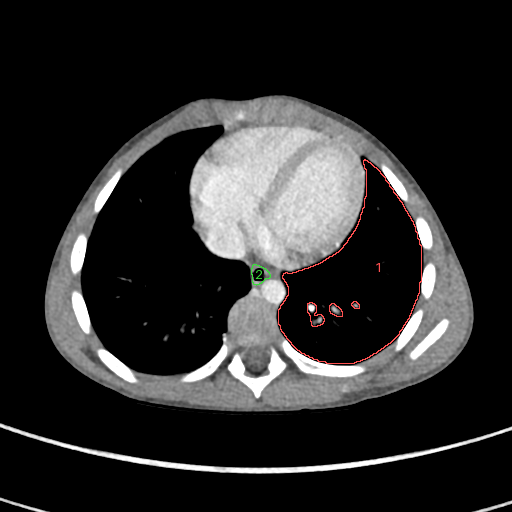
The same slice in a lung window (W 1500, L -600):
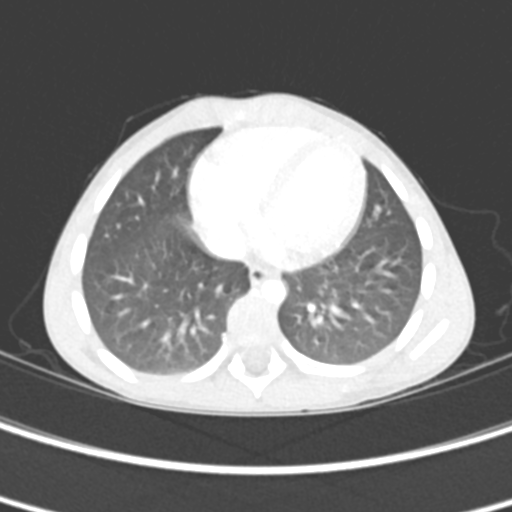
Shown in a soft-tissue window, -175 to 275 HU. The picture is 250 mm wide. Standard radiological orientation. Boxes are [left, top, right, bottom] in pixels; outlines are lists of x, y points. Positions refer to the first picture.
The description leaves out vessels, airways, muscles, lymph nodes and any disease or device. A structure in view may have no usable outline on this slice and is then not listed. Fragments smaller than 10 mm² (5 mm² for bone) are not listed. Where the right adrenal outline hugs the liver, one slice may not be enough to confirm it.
Transverse CT slice, 5 y, male, with contrast.
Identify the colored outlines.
1: left lung
2: esophagus
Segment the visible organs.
Spinal canal: [244, 344, 268, 369]
Right lung: outline 212,126 219,126 222,131 198,155 189,173 189,228 213,256 242,262 249,271 249,288 227,310 221,344 204,363 170,373 140,371 117,357 103,343 92,324 82,289 88,241 117,184 147,152 176,134
Left lung: outline 364,159 385,177 413,221 421,245 419,293 409,318 390,343 354,363 326,363 301,353 281,331 278,309 288,294 282,275 321,262 347,241 364,206 with a hole 310,302 316,306 314,314 320,314 324,319 316,326 311,324 307,311 with a hole 332,303 341,310 341,316 330,312
Heart: outline 252,126 300,126 332,135 353,148 363,167 362,198 348,234 329,253 295,269 276,267 251,253 240,258 218,255 209,250 194,223 191,178 198,160 220,138
Esophagus: [251, 264, 270, 285]
Bones: [70, 235, 86, 273]; [72, 292, 89, 333]; outline 118,171 120,172 120,174 116,183 99,210 95,211 94,205 98,194; outline 100,349 105,350 120,361 128,368 136,380 130,382 110,369 98,355 98,351; outline 224,345 227,347 227,352 224,358 211,373 194,381 183,380 187,375 207,364 220,351; outline 272,350 285,364 285,367 262,389 259,396 256,397 249,387 232,374 228,369 228,366 231,363 234,356 237,354 244,366 243,374 245,376 251,378 266,376 270,372 268,369 268,365 270,363; outline 285,340 298,353 316,362 336,366 359,366 363,368 363,370 351,376 340,377 307,373 300,369 297,364 284,351 282,343; [382, 166, 407, 200]; outline 419,310 422,311 422,316 417,329 401,348 396,349 397,341 401,333 412,316; outline 444,319 448,321 447,327 444,332 416,358 413,359 410,356 410,353; [416, 218, 432, 248]; [422, 264, 435, 298]
Skin surface: outline 274,95 300,98 352,120 372,134 417,183 455,251 469,288 473,321 462,349 448,365 418,383 373,399 314,409 202,409 159,403 148,398 129,397 79,371 65,359 50,336 44,298 58,243 94,179 131,138 185,104 204,98 243,99